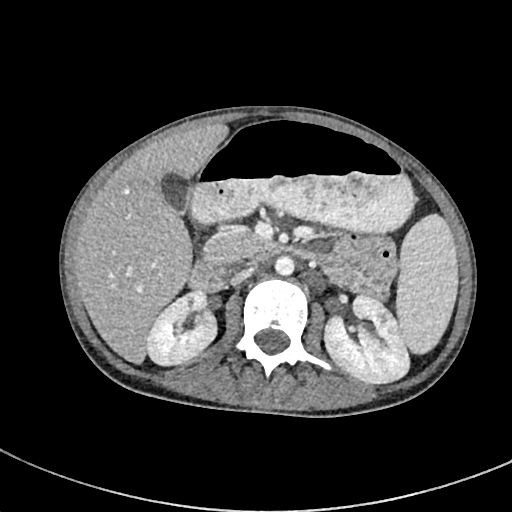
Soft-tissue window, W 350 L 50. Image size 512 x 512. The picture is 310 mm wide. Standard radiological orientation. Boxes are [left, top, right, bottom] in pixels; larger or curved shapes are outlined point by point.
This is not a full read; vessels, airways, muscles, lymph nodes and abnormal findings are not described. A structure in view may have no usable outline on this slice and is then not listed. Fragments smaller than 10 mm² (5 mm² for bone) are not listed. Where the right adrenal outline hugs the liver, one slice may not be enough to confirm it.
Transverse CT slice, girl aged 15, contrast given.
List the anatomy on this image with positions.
- Liver: outline 213,125 224,125 228,132 193,173 166,166 157,175 156,187 161,203 185,226 191,242 192,259 184,285 159,311 146,332 143,360 134,363 108,344 82,301 74,261 78,230 98,191 127,158 169,136
- Right kidney: outline 194,290 206,296 205,307 216,321 215,337 202,350 182,363 173,365 156,363 146,353 146,339 151,326 164,308
- Gallbladder: [159, 169, 191, 215]
- Stomach: outline 274,119 323,124 365,138 388,151 403,166 413,187 415,202 406,222 387,233 365,234 308,221 261,204 241,219 218,222 200,230 195,228 188,213 198,173 237,130
- Duodenum: [188, 262, 229, 293]; outline 284,245 296,246 310,250 315,252 317,254 317,257 313,260 309,260 292,253 283,252 261,263 255,265 248,265 248,262 256,256 273,248
- Pancreas: [201, 232, 276, 264]
- Spinal canal: [258, 332, 284, 353]
- Small intestine: outline 354,234 369,237 389,236 393,241 397,271 386,301 334,285 320,267 319,262 324,254 329,252 341,238
- Left kidney: outline 358,296 368,296 383,304 399,328 410,366 404,375 394,381 358,381 333,360 326,348 324,328 326,322 334,316 341,317 345,333 357,345 359,339 355,325 362,326 371,333 375,331 375,325 371,321 361,320 354,313 353,303
- Spleen: outline 429,214 439,215 453,237 457,289 442,335 429,351 415,354 404,339 397,317 400,249 411,228
- Bones: outline 270,280 281,280 292,284 305,296 307,316 300,341 304,350 325,362 329,366 328,369 307,359 298,359 293,364 287,361 280,362 267,375 260,361 255,358 249,359 246,351 237,346 245,332 246,298 258,284 with a hole 268,326 283,330 290,338 290,345 285,350 271,356 265,354 253,341 254,334
- Skin surface: outline 235,106 311,108 352,120 417,159 441,183 457,206 475,255 477,285 473,314 463,344 452,363 417,396 384,409 338,417 297,417 210,409 158,399 123,387 104,374 81,347 64,306 58,266 62,231 75,198 109,159 141,137 198,112